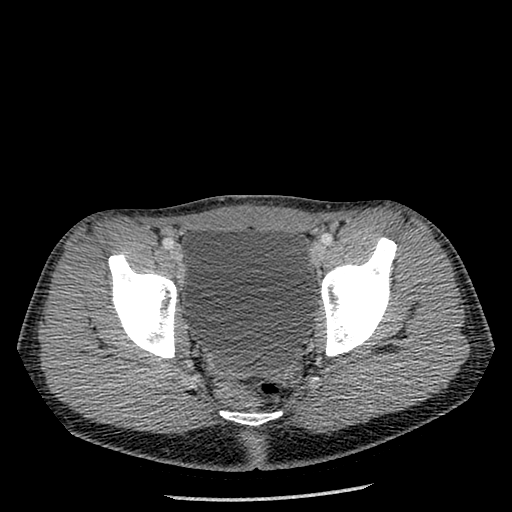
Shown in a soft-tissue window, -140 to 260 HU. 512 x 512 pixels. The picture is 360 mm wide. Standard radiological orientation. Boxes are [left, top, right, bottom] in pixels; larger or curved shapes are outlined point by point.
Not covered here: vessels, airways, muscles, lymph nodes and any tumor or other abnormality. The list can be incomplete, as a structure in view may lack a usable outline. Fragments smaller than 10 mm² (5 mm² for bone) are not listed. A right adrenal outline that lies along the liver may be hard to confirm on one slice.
Axial CT, 15-year-old boy.
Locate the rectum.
At [213, 380, 281, 409].
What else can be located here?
Urinary bladder: outline 254,229 291,230 309,240 317,314 309,339 293,364 264,373 240,373 212,363 188,328 182,305 185,280 182,238 185,233 195,230
Skeleton: outline 121,254 136,273 163,276 175,287 174,353 171,357 161,357 143,349 127,335 122,326 114,306 112,275 108,263 111,256; outline 222,411 237,412 241,414 272,414 275,412 279,412 280,414 277,417 268,419 256,425 252,425 249,423 241,423 232,419 228,419 220,413; outline 381,238 395,244 395,255 389,273 389,297 383,315 364,342 347,351 328,355 322,281 340,266 365,263
Outer skin contour: outline 230,194 275,194 356,203 388,200 411,208 433,223 459,255 491,333 491,353 468,397 445,415 382,445 334,461 283,471 255,469 246,473 217,473 184,469 116,453 71,432 37,388 18,347 28,305 53,248 75,224 97,212 120,208 165,208